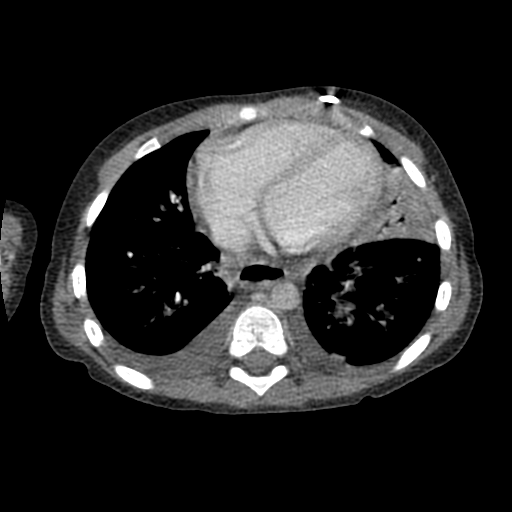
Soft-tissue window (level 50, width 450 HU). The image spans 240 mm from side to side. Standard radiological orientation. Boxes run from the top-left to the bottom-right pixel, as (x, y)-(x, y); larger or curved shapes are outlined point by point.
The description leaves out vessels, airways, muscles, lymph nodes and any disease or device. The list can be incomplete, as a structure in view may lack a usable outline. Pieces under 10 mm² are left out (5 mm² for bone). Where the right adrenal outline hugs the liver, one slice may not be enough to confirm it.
Axial CT image, 5-year-old boy, with intravenous and oral contrast.
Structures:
The spinal canal is at (244, 349)-(272, 374). Right lung at outline (193, 132) (205, 135) (187, 160) (183, 177) (185, 190) (183, 193) (169, 188) (167, 199) (191, 223) (192, 231) (205, 237) (216, 251) (214, 258) (203, 262) (193, 273) (199, 280) (209, 274) (219, 279) (225, 286) (228, 301) (179, 348) (167, 353) (146, 353) (118, 340) (103, 325) (92, 306) (86, 284) (88, 246) (98, 217) (127, 170) (148, 154) with a hole (141, 283) (147, 288) (144, 291) (126, 294) (127, 287) (133, 288) with a hole (179, 289) (187, 292) (189, 305) (163, 320) (159, 312) (160, 303). Left lung: outline (391, 239) (421, 240) (437, 247) (439, 281) (435, 299) (423, 325) (401, 350) (375, 363) (351, 363) (341, 353) (325, 349) (310, 330) (303, 311) (308, 277) (318, 266) (330, 270) (343, 252) with a hole (342, 300) (354, 305) (354, 321) (349, 326) (336, 315) (337, 304); (378, 147)-(393, 162). Heart: outline (271, 118) (321, 122) (364, 137) (375, 148) (381, 163) (377, 197) (367, 219) (358, 228) (321, 251) (293, 258) (257, 258) (222, 253) (204, 236) (192, 214) (187, 189) (190, 162) (211, 134). The esophagus is at (237, 262)-(286, 287). Skeleton at (71, 264)-(85, 297); (84, 319)-(103, 346); (86, 191)-(107, 225); outline (116, 366) (124, 366) (143, 374) (149, 379) (151, 387) (146, 389) (140, 388) (126, 381) (117, 373); (135, 138)-(159, 157); (230, 306)-(286, 356); outline (277, 366) (283, 366) (286, 370) (286, 373) (283, 377) (273, 383) (261, 395) (259, 395) (248, 385) (237, 379) (234, 379) (230, 375) (231, 369) (233, 367) (237, 367) (251, 377) (264, 377) (268, 376) (272, 372) (272, 370); (241, 107)-(256, 119); (362, 128)-(370, 135); outline (426, 334) (429, 335) (429, 341) (424, 349) (408, 364) (397, 369) (396, 366) (404, 352) (420, 337); (402, 157)-(425, 187); (435, 220)-(450, 249); (436, 282)-(451, 310). Outer skin contour: outline (303, 86) (341, 87) (382, 98) (417, 121) (441, 152) (470, 219) (482, 284) (481, 304) (471, 332) (458, 352) (445, 363) (389, 393) (335, 408) (260, 414) (170, 409) (128, 397) (104, 385) (81, 366) (59, 354) (44, 331) (35, 279) (17, 301) (11, 303) (1, 298) (1, 212) (11, 206) (19, 206) (32, 216) (45, 234) (52, 226) (81, 165) (116, 128) (148, 110) (172, 102).